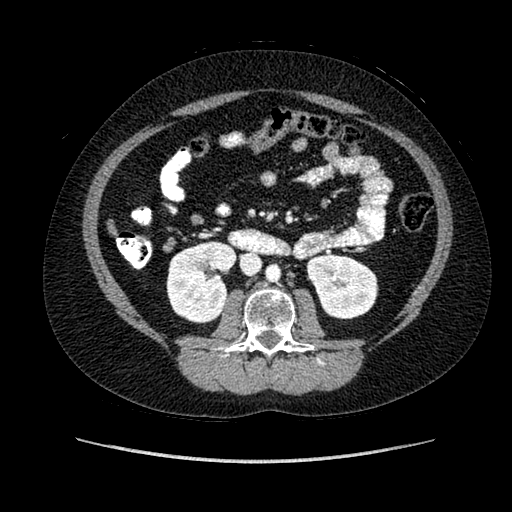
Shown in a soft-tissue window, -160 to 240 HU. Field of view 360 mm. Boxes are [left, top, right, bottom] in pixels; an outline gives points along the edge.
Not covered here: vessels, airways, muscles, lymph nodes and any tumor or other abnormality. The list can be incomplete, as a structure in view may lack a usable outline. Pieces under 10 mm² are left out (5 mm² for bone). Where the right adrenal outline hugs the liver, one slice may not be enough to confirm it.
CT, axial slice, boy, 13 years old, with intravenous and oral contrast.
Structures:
Large bowel: outline 111,220 113,220 118,227 131,228 146,235 151,240 153,244 153,254 145,266 140,269 133,269 118,251 106,227 107,223; [188, 137, 209, 157]; outline 277,105 336,116 346,124 365,129 368,133 367,138 361,143 346,146 339,139 334,141 328,138 312,138 302,132 292,131 263,151 257,154 252,153 248,148 251,138 261,128 270,108; [396, 191, 435, 234]. Small bowel at [128, 204, 153, 226]; outline 180,143 184,144 184,147 191,156 192,160 188,166 179,170 178,180 185,191 185,201 178,207 176,216 174,217 166,210 165,197 161,193 157,178 160,167 175,152; [214, 202, 230, 217]; [216, 129, 249, 147]; [262, 168, 279, 184]; outline 327,140 343,148 361,145 384,165 392,191 384,202 385,233 370,245 324,249 297,260 292,257 292,241 295,238 328,227 345,229 356,219 358,199 363,189 363,183 357,177 335,177 315,185 296,180 297,176 313,169 325,159 322,148; [293, 135, 309, 151]. The right kidney is at outline 209,241 228,244 234,250 236,258 225,271 212,267 204,270 206,278 218,277 222,280 227,296 223,308 215,318 205,322 195,322 172,309 168,299 166,279 170,260 174,255 186,248. Duodenum: [227, 229, 291, 255]. Vertebral canal at [258, 329, 280, 347]. The left kidney is at outline 327,254 349,256 367,266 376,275 377,296 372,306 361,315 352,318 337,318 322,308 306,265 315,256. Bone at outline 261,290 278,290 288,296 293,306 294,315 290,328 291,338 295,342 304,342 313,346 312,349 303,351 279,349 268,353 258,349 251,351 247,346 243,350 225,351 226,348 234,343 239,344 246,340 248,327 244,318 244,308 248,299 with a hole 268,326 272,326 283,336 271,350 265,348 255,338 257,334. Body surface (skin) at outline 252,48 314,52 346,60 381,76 417,105 449,145 469,179 489,243 491,289 487,310 466,353 443,375 415,393 367,411 339,417 303,417 275,411 232,419 181,417 141,407 98,385 69,358 52,330 42,285 46,236 62,185 87,142 125,100 160,74 205,54.